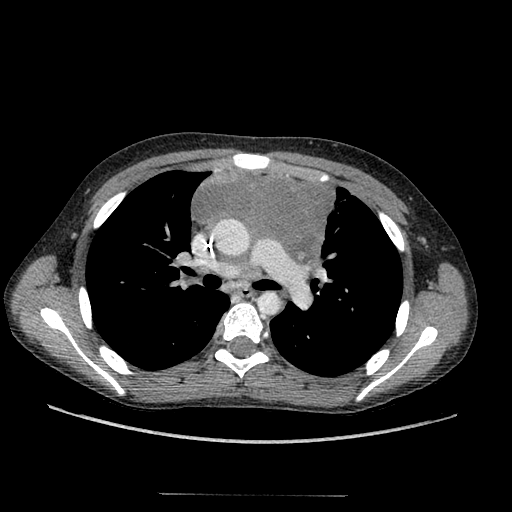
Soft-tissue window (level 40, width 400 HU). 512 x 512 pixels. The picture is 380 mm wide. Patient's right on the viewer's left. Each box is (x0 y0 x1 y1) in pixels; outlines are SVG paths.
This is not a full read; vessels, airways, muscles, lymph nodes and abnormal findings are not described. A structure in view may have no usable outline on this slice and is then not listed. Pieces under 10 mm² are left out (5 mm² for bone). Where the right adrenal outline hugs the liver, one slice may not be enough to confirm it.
Axial CT, 15-year-old male, IV and oral contrast given.
Structures:
Right lung: outline M176 171L206 174L189 200V249L173 257L150 243L141 245L165 256L169 260L167 265L178 270L179 276L165 286L182 290L191 286L204 288V277L210 274L219 279V286L215 289L229 299V305L215 324L209 340L196 353L168 367L145 369L125 359L98 330L86 282V263L94 237L124 199L151 178Z with a hole M165 221L172 235L170 242L162 239Z. Spinal canal: outline M241 335L250 338L255 345V351L249 356L236 355L229 348L233 339Z. Esophagus: outline M240 288H250L256 291L257 294L254 298H243L238 293V289Z. The left lung is at outline M341 188L371 211L395 248L401 265V296L391 332L375 351L344 373L317 375L295 365L278 350L270 323L288 303L306 312L324 286L334 282L324 265L338 253H325L323 246L328 217L347 199L338 200L337 190Z. Bones: outline M43 308L52 309L58 314L75 343L84 355L111 376L123 390L122 393H119L101 374L98 373L78 353L68 337L62 331L59 329L52 328L44 321L40 314V311Z; outline M81 288L85 290L89 301L91 314L90 327H88L84 323L80 311L79 292Z; outline M120 193H123L121 200L108 216L98 226L95 227L94 220L102 206L111 198Z; outline M101 347H106L118 355L123 360L130 373H120L113 369L101 356Z; outline M220 349L227 351L237 359L248 358L257 352L263 353L267 356L268 359L265 362H260L253 365L240 377L229 366L216 358L215 354Z; outline M239 303H246L251 305L254 308L262 325L261 330L259 332V341L256 343L246 335H237L230 340L224 338V319L229 311Z; outline M238 154H252L264 156L268 159V162L264 167L252 169L241 167L237 165L234 161V156Z; (321 176 327 180); outline M428 326L435 328L437 331L435 339L430 344L418 348L389 377L375 385L361 399H358V396L366 387L391 371L405 358L417 343L421 333Z; outline M382 350L388 351V356L386 360L378 369L373 373L369 374L367 372L366 367L367 363L375 354Z; outline M380 214L387 216L396 225L404 243L402 250L393 242L387 233L380 219Z; outline M405 301L408 303L409 307L408 318L404 330L398 335L396 330V318L400 306Z. Skin surface: outline M181 132L332 140L369 152L401 172L451 229L473 279L477 320L471 343L461 360L443 378L424 389L347 415L212 407L159 411L133 409L71 381L40 362L18 341L10 325L4 291L13 273L80 183L98 164L142 140Z.